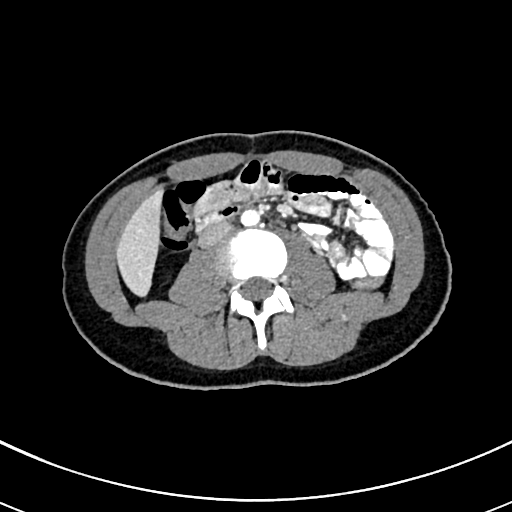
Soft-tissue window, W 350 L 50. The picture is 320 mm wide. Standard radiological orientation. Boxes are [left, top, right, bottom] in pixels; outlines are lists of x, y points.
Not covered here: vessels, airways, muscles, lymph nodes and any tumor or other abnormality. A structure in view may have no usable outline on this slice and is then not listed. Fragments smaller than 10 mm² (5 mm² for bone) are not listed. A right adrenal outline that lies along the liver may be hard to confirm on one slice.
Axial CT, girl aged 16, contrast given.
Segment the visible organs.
Liver at outline 158,190 162,191 162,196 157,252 149,291 145,296 140,297 129,289 122,277 117,259 118,245 133,214 146,199. Duodenum: outline 230,205 238,205 240,207 240,211 232,217 210,224 200,232 197,232 195,230 196,224 200,223 207,213. The small intestine is at outline 253,159 267,159 282,173 284,183 293,174 307,173 340,174 357,185 380,211 391,231 393,256 387,273 343,281 325,250 298,228 298,222 332,227 334,230 326,237 327,241 334,239 341,243 349,256 356,245 367,249 369,245 362,237 342,226 342,209 350,205 347,199 333,201 329,218 298,211 283,194 231,203 198,217 193,215 195,204 208,187 221,180 234,179. Large intestine at outline 200,178 209,178 213,182 205,188 192,207 192,223 187,233 189,247 184,251 164,249 159,241 161,204 164,192 178,182; [351, 276, 385, 290]. The right kidney is at [163, 269, 172, 280]. The skeleton is at [229, 230, 287, 280]; outline 276,286 279,286 285,290 293,310 289,312 284,309 272,313 266,319 264,324 264,335 266,343 262,349 258,346 258,337 254,321 250,317 243,315 231,308 231,295 233,291 236,291 244,299 250,301 253,305 254,313 258,315 263,311 263,304 265,299 273,293. The outer skin contour is at outline 274,130 312,132 356,146 393,167 420,194 439,225 451,261 449,298 435,326 410,351 390,364 361,377 327,385 184,389 141,379 104,359 76,329 63,298 62,256 68,234 79,214 118,175 162,148 206,134.